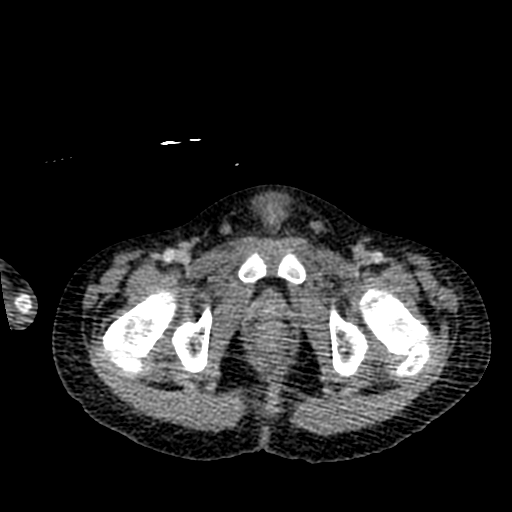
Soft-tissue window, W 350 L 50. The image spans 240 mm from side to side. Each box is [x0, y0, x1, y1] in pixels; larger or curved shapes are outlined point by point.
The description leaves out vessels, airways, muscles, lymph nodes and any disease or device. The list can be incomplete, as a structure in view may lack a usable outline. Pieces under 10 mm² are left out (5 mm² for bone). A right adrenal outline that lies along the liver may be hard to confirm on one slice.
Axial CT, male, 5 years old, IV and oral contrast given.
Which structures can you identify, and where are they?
[{"structure": "right proximal femur", "location": ["outline 163,291 174,296 175,311 147,354 142,370 139,373 133,373 118,367 104,350 103,339 106,331 113,323 139,304"], "area": "about 7.5 cm² on this slice"},
{"structure": "left proximal femur", "location": ["outline 377,291 385,291 393,295 423,329 426,340 421,345 427,350 427,359 424,365 413,373 404,373 402,368 416,344 414,343 407,351 398,355 370,329 366,322 363,302 370,294"], "area": "about 6.6 cm² on this slice"},
{"structure": "other bones", "location": ["outline 206,309 209,310 212,319 209,329 207,362 201,370 192,372 185,369 175,350 172,338 186,322 196,323", "outline 254,254 256,254 262,260 265,265 266,271 264,275 257,278 254,281 245,282 240,278 238,273 246,261", "outline 288,254 291,254 304,269 305,278 300,283 294,283 278,274 279,265", "outline 333,310 344,321 353,326 364,337 367,344 363,355 364,357 356,370 349,375 342,375 336,371 332,363 332,341 329,323 330,315", "[357, 299, 363, 311]"]},
{"structure": "outer skin contour", "location": ["outline 264,184 287,185 307,191 368,226 440,252 468,274 483,300 489,321 490,350 479,378 449,410 390,448 363,457 325,463 264,453 214,460 175,457 144,447 97,422 75,401 60,380 52,355 54,313 69,279 86,260 122,240 181,224 236,191"]}]